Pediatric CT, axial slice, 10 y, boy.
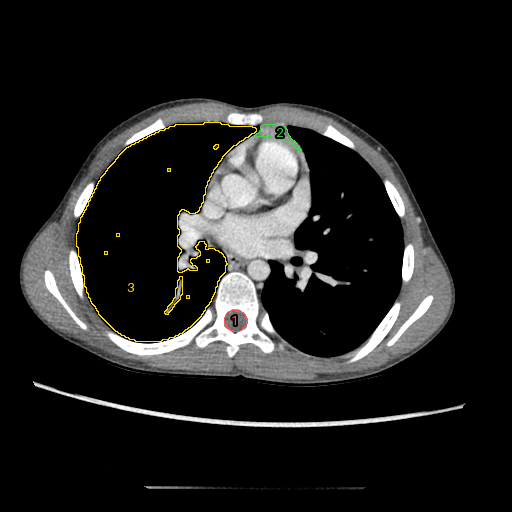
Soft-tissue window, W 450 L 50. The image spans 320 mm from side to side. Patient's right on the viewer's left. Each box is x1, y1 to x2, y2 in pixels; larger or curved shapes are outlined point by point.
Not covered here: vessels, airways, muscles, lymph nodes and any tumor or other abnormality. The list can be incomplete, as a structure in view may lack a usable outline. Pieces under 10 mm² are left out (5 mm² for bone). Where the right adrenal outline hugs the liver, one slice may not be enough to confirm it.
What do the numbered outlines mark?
1: spinal canal
2: thymus
3: right lung
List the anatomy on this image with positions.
| Structure | Location |
|---|---|
| Right lung | outline [204, 122, 256, 128, 254, 133, 222, 157, 207, 182, 199, 210, 189, 213, 182, 209, 177, 216, 177, 245, 181, 249, 177, 270, 197, 269, 190, 259, 200, 254, 195, 246, 204, 241, 206, 249, 214, 248, 223, 254, 227, 263, 225, 272, 217, 282, 211, 301, 190, 327, 161, 341, 135, 341, 115, 331, 98, 314, 88, 297, 76, 246, 78, 223, 100, 177, 126, 147, 175, 124] with a hole [180, 276, 182, 293, 166, 314, 164, 312, 175, 297]; about 91.7 cm² on this slice |
| Heart | outline [253, 139, 275, 139, 291, 146, 302, 156, 309, 176, 307, 212, 286, 247, 275, 256, 249, 257, 222, 245, 208, 230, 202, 214, 209, 183, 225, 157]; about 38.9 cm² on this slice |
| Spinal canal | x1=224 y1=310 x2=247 y2=331 |
| Esophagus | x1=229 y1=254 x2=244 y2=269 |
| Thymus | outline [263, 124, 275, 124, 284, 126, 287, 129, 287, 132, 290, 137, 297, 143, 301, 150, 299, 151, 287, 141, 275, 137, 254, 137, 253, 136, 260, 130, 260, 126]; about 2.0 cm² on this slice |
| Left lung | outline [290, 127, 316, 132, 360, 156, 379, 177, 401, 226, 403, 253, 397, 295, 374, 329, 356, 347, 338, 355, 313, 355, 293, 345, 276, 330, 262, 302, 262, 291, 272, 271, 271, 261, 283, 267, 285, 277, 293, 281, 293, 287, 300, 292, 305, 290, 312, 276, 332, 288, 351, 284, 345, 279, 316, 271, 312, 266, 318, 261, 318, 253, 309, 247, 298, 248, 294, 240, 300, 225, 311, 216, 312, 185, 306, 154, 290, 134] with a hole [315, 213, 322, 216, 312, 222, 310, 217]; about 74.6 cm² on this slice |
| Skeleton | outline [47, 270, 52, 274, 58, 291, 68, 307, 75, 316, 85, 325, 84, 329, 75, 321, 59, 300, 46, 287, 44, 276]; x1=69 y1=251 x2=82 y2=295; outline [89, 184, 92, 184, 91, 193, 82, 211, 79, 215, 76, 216, 74, 214, 75, 205, 82, 192]; outline [208, 310, 211, 313, 211, 319, 194, 335, 188, 343, 168, 352, 151, 355, 134, 354, 120, 347, 108, 335, 109, 333, 112, 333, 128, 341, 140, 344, 154, 344, 158, 342, 164, 342, 188, 331, 203, 317]; outline [159, 119, 161, 120, 163, 127, 152, 131, 130, 143, 126, 143, 134, 134, 150, 126]; outline [232, 274, 243, 274, 253, 284, 257, 301, 255, 324, 273, 344, 273, 349, 269, 352, 265, 352, 259, 346, 247, 342, 240, 344, 237, 347, 238, 349, 230, 356, 227, 351, 229, 344, 223, 340, 211, 341, 203, 347, 200, 347, 196, 342, 196, 338, 214, 324, 217, 317, 216, 299, 221, 282, 225, 277] with a hole [231, 309, 239, 309, 246, 316, 246, 326, 234, 333, 223, 323, 225, 314]; x1=228 y1=113 x2=261 y2=123; x1=262 y1=314 x2=272 y2=331; outline [328, 126, 331, 126, 345, 136, 351, 141, 353, 146, 351, 147, 325, 135, 324, 133]; outline [397, 303, 399, 304, 399, 311, 389, 331, 370, 352, 359, 359, 352, 361, 351, 360, 356, 354, 369, 341, 389, 311]; outline [387, 181, 396, 189, 404, 204, 403, 215, 400, 215, 396, 211, 388, 195, 385, 184]; outline [430, 295, 432, 297, 431, 303, 424, 313, 412, 322, 391, 345, 388, 345, 387, 343, 412, 315, 422, 301]; x1=402 y1=245 x2=414 y2=281 |
| Outer skin contour | outline [185, 98, 206, 98, 243, 107, 276, 103, 314, 106, 345, 118, 374, 138, 392, 156, 405, 176, 449, 270, 454, 303, 441, 329, 407, 358, 370, 377, 346, 383, 297, 387, 239, 377, 209, 379, 131, 371, 73, 346, 44, 323, 26, 301, 20, 284, 20, 266, 29, 243, 58, 206, 91, 151, 110, 131, 152, 106] |